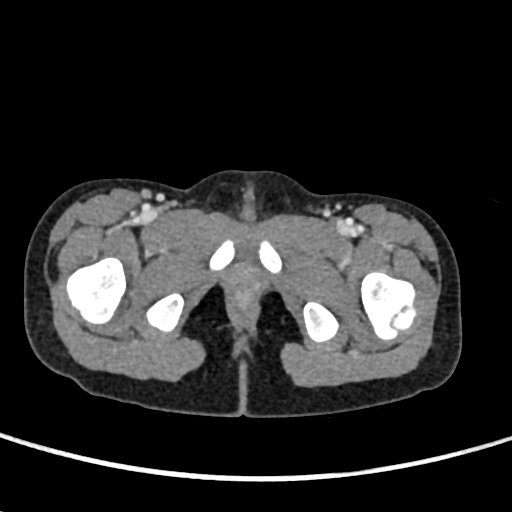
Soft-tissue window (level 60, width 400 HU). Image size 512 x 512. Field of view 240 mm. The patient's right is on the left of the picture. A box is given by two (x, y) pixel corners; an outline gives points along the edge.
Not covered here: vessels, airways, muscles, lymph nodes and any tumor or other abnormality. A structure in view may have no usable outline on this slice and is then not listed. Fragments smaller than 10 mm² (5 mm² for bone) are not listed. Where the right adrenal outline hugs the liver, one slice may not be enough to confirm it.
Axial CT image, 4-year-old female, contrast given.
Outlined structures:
[{"structure": "rectum", "location": ["(234, 289)-(255, 310)"]},
{"structure": "right proximal femur", "location": ["outline (106, 258) (115, 258) (120, 262) (124, 277) (124, 290) (112, 315) (106, 321) (96, 323) (88, 321) (72, 303) (68, 295) (67, 283) (70, 277) (80, 268) (91, 266)"]},
{"structure": "left proximal femur", "location": ["outline (372, 273) (381, 273) (406, 282) (414, 291) (414, 316) (411, 323) (402, 331) (388, 338) (383, 338) (376, 332) (362, 300) (362, 282) (367, 275)"]},
{"structure": "other bones", "location": ["outline (174, 293) (179, 294) (181, 296) (183, 300) (183, 305) (177, 323) (171, 330) (164, 331) (153, 326) (148, 321) (146, 314) (148, 310) (158, 301)", "outline (228, 240) (232, 242) (234, 250) (233, 257) (221, 269) (212, 269) (210, 266) (210, 260) (212, 256) (222, 244)", "outline (264, 241) (266, 241) (273, 248) (281, 261) (281, 267) (276, 272) (270, 271) (262, 263) (260, 259) (259, 250) (262, 242)", "outline (308, 302) (315, 302) (321, 305) (334, 317) (337, 322) (338, 327) (336, 332) (329, 339) (323, 341) (316, 341) (311, 338) (307, 332) (303, 309)"]},
{"structure": "outer skin contour", "location": ["outline (225, 170) (277, 172) (317, 192) (382, 195) (405, 201) (428, 214) (451, 245) (460, 281) (461, 350) (448, 378) (403, 403) (351, 415) (292, 421) (213, 420) (153, 413) (99, 397) (44, 365) (26, 334) (23, 273) (32, 233) (53, 201) (70, 188) (91, 180) (134, 178) (184, 186)"]}]